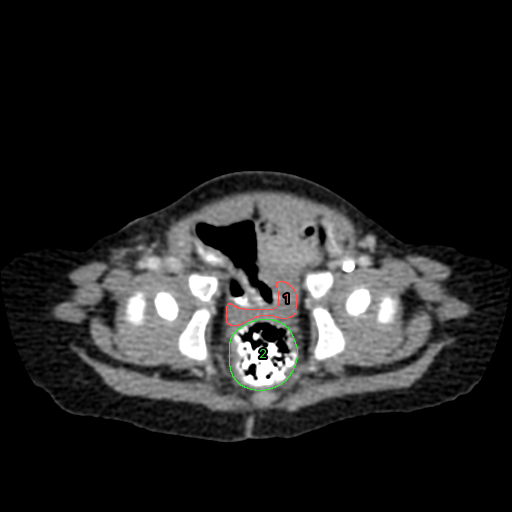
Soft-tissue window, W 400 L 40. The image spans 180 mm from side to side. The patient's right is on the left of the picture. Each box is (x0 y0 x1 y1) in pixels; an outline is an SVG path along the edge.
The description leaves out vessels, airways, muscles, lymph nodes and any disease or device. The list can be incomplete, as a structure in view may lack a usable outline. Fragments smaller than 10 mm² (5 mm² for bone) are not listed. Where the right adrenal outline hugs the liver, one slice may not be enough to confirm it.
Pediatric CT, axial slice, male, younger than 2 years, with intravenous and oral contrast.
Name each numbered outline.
1: urinary bladder
2: rectum
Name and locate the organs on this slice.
Right femoral head at (126 292 145 324); (155 292 177 319). The small intestine is at outline M254 212L296 222L326 219L335 224L338 232L340 252L325 258L314 268H303L298 284L277 279L274 282L276 303L271 307H255L248 287L239 275L203 261L193 238L192 224L196 221L224 223Z. Large intestine at (226 274 248 305). Urinary bladder: outline M278 281H284L288 283L295 291L296 308L295 313L292 316L287 318H279L272 315H260L238 325H230L226 322V306L228 303L245 309H272L276 307L278 304L276 282Z. Rectum: outline M257 319H272L284 324L290 330L297 347L296 362L287 379L275 387L264 390L240 385L232 376L229 366V342L232 334L241 326Z. Left femoral head at (346 289 369 314); (378 297 396 323). Other bones at (179 309 209 359); (189 275 217 301); (306 273 332 297); (313 308 344 358). Skin surface at outline M242 170H273L301 176L338 194L402 240L451 246L504 266L508 273V290L501 326L485 368L473 388L433 407L373 413L295 437L233 442L158 433L124 421L76 415L58 406L35 383L18 349L4 299V266L29 250L88 248L103 236L168 205L199 184Z.